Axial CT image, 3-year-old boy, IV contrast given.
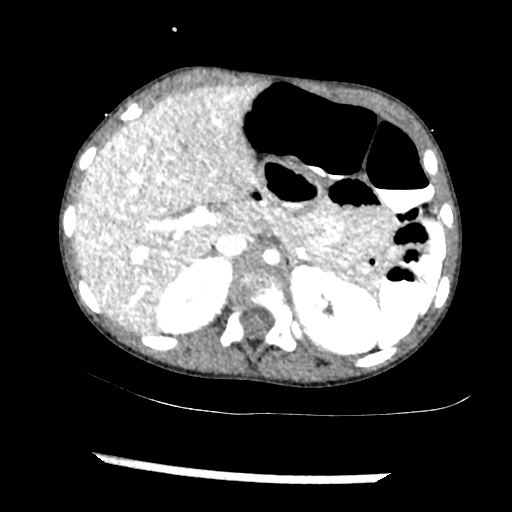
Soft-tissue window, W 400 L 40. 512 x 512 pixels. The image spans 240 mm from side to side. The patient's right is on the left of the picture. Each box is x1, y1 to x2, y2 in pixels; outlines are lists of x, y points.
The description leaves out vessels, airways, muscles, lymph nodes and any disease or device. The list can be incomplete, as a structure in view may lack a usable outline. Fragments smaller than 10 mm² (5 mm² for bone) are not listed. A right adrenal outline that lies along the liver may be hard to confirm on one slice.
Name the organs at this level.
Vertebral canal, liver, stomach, pancreas, duodenum, small bowel, large bowel, right kidney and left kidney.
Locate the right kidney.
Outline [212, 255, 226, 256, 233, 264, 231, 285, 221, 311, 209, 323, 194, 331, 179, 334, 162, 331, 156, 323, 156, 309, 163, 290, 187, 267]; area 9.5 cm².
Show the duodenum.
At x1=247 y1=184 x2=265 y2=201.
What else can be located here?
Vertebral canal: x1=238 y1=306 x2=274 y2=339
Liver: outline [259, 82, 261, 85, 243, 106, 238, 122, 241, 141, 259, 178, 259, 182, 251, 184, 245, 191, 245, 208, 260, 223, 259, 231, 254, 235, 222, 232, 206, 255, 171, 277, 155, 303, 154, 322, 158, 334, 143, 335, 118, 325, 105, 314, 89, 291, 77, 257, 76, 208, 92, 161, 125, 125, 172, 94, 196, 87]; area 65.4 cm²
Stomach: x1=260 y1=159 x2=321 y2=210; area 5.0 cm²
Pancreas: outline [265, 200, 289, 212, 299, 224, 304, 236, 321, 251, 328, 253, 333, 258, 335, 261, 335, 267, 332, 270, 328, 270, 318, 266, 310, 260, 308, 253, 303, 246, 291, 246, 287, 244, 275, 227, 265, 221, 253, 217, 247, 208, 247, 202, 251, 201, 259, 203]; area 4.1 cm²
Small bowel: outline [347, 178, 363, 180, 392, 214, 402, 214, 419, 206, 417, 219, 428, 237, 424, 245, 408, 245, 402, 251, 398, 260, 386, 270, 377, 297, 338, 275, 336, 258, 306, 236, 294, 215, 294, 212, 304, 210, 319, 200, 323, 191, 321, 182, 331, 183]; area 18.5 cm²
Large bowel: outline [275, 80, 291, 82, 332, 100, 368, 106, 401, 127, 419, 148, 421, 162, 435, 188, 445, 241, 445, 259, 424, 317, 391, 347, 381, 349, 378, 346, 383, 324, 381, 287, 388, 270, 399, 262, 408, 248, 423, 248, 428, 244, 428, 230, 418, 217, 421, 207, 417, 203, 394, 213, 361, 177, 326, 181, 278, 157, 252, 160, 242, 139, 240, 118, 253, 95, 263, 85]; area 42.9 cm²
Left kidney: outline [301, 264, 316, 267, 357, 286, 374, 299, 380, 311, 381, 325, 377, 341, 370, 349, 353, 354, 333, 352, 317, 344, 304, 332, 293, 310, 290, 287, 291, 274]; area 13.0 cm²
Bone: x1=63 y1=206 x2=75 y2=236; x1=79 y1=147 x2=96 y2=169; x1=79 y1=281 x2=100 y2=312; x1=121 y1=103 x2=141 y2=120; x1=142 y1=336 x2=176 y2=350; outline [235, 312, 239, 313, 238, 320, 242, 327, 243, 335, 239, 340, 232, 341, 228, 345, 224, 346, 221, 343, 220, 338, 226, 329, 228, 319]; outline [270, 279, 281, 291, 283, 295, 282, 301, 289, 308, 292, 314, 292, 320, 298, 324, 301, 331, 300, 337, 296, 337, 293, 332, 291, 330, 290, 331, 295, 342, 295, 347, 291, 351, 285, 350, 276, 344, 268, 343, 265, 340, 267, 333, 275, 323, 275, 318, 270, 310, 264, 305, 256, 303, 252, 300, 260, 289, 268, 288, 271, 285]; x1=356 y1=347 x2=395 y2=367; x1=423 y1=150 x2=437 y2=174; x1=435 y1=276 x2=449 y2=307; x1=440 y1=204 x2=453 y2=227
Body surface (skin): outline [190, 66, 252, 70, 288, 81, 326, 80, 366, 86, 403, 103, 428, 129, 443, 157, 455, 193, 461, 224, 461, 256, 453, 297, 443, 318, 431, 335, 404, 360, 371, 377, 327, 387, 293, 387, 197, 377, 159, 367, 132, 355, 108, 339, 84, 314, 64, 271, 58, 231, 64, 189, 74, 159, 93, 130, 120, 102, 152, 80]